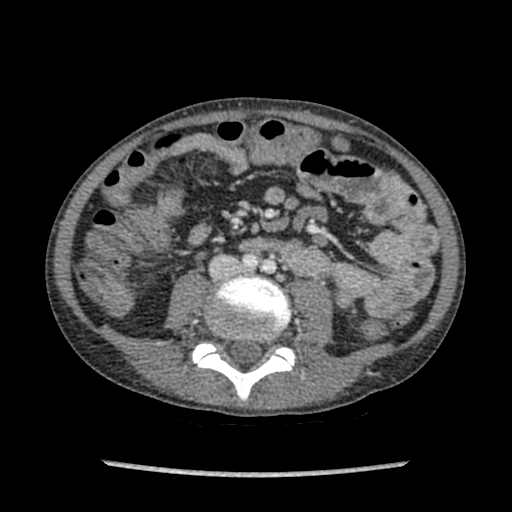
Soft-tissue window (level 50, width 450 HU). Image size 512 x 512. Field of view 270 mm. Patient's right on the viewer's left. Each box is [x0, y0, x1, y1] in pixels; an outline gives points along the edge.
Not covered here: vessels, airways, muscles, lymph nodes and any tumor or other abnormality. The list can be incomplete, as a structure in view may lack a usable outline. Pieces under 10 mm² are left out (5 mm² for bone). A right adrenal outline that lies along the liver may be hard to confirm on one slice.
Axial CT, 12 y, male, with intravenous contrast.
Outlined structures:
Small intestine: outline 199,133 211,135 225,147 242,147 249,168 231,174 229,164 226,161 220,159 212,152 200,148 180,154 169,155 164,157 155,170 147,175 134,188 130,194 131,200 128,203 115,208 109,205 105,197 116,196 122,193 131,180 146,173 151,165 150,157 152,154 168,150 189,136; [157, 184, 183, 215]; [187, 223, 209, 246]; outline 317,148 337,156 367,155 403,179 421,199 425,220 439,234 439,243 430,256 433,281 423,298 386,316 369,313 364,299 353,301 348,307 340,307 326,277 295,274 276,251 243,251 238,247 242,241 254,237 302,241 319,247 332,260 373,274 379,273 374,267 370,247 383,229 366,220 363,204 326,188 317,191 322,195 320,199 305,196 296,188 296,163. Large intestine: outline 136,204 149,204 161,214 170,226 172,244 163,252 134,254 131,257 126,277 136,299 125,314 112,317 86,293 76,276 76,267 85,256 85,233 90,228 93,214 103,206 116,210; outline 134,149 141,150 147,153 149,157 147,169 142,173 132,176 127,181 122,191 115,194 105,193 101,188 101,181 103,177 117,164 125,154; outline 180,128 183,129 186,134 183,139 164,149 156,151 152,150 152,143 156,138 165,132; outline 263,118 275,118 310,126 321,133 322,140 293,162 255,165 248,159 244,140 237,145 230,146 222,143 214,135 216,124 223,120 238,119 250,127; [331, 136, 350, 151]; outline 405,311 412,311 415,313 407,323 400,327 390,330 383,337 375,340 368,340 362,335 360,326 366,319 374,318 386,323 398,313. Bones at outline 202,343 211,344 215,348 214,354 216,353 228,365 242,374 257,369 273,355 276,355 275,352 277,349 283,347 291,350 294,356 294,363 290,370 276,371 261,377 252,384 246,398 243,399 237,393 234,383 226,375 211,368 199,367 194,362 192,354 195,348; outline 240,277 259,278 276,286 287,303 287,309 289,311 287,322 283,325 277,325 278,322 276,317 270,312 252,312 245,306 229,303 224,297 218,296 218,292 224,284. Skin surface: outline 240,97 303,100 358,116 403,145 432,174 447,195 463,237 463,291 455,317 442,342 428,361 404,381 322,413 231,417 178,407 126,389 86,364 64,337 48,299 45,262 52,225 74,183 105,151 148,122 191,104.